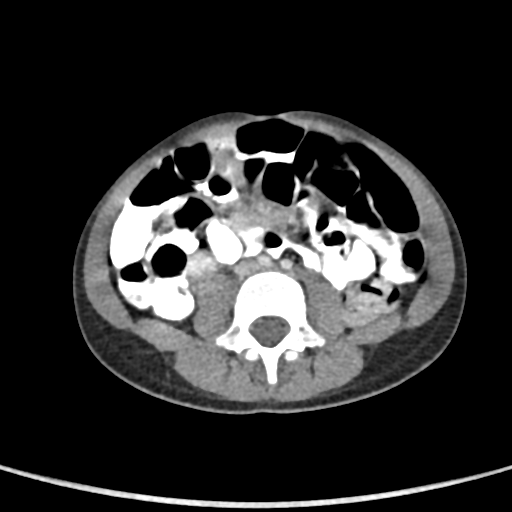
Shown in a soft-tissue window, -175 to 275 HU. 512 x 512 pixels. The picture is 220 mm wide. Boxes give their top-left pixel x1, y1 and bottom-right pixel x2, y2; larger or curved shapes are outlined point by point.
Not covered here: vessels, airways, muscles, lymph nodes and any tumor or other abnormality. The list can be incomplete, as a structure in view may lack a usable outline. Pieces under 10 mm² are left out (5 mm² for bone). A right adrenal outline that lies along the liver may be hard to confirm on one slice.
Pediatric CT, axial slice, 3 y, female, with contrast.
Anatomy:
- Small intestine: outline [268, 117, 282, 118, 361, 142, 402, 179, 419, 211, 427, 254, 425, 272, 417, 282, 399, 286, 373, 270, 338, 290, 321, 273, 306, 267, 293, 255, 276, 260, 267, 254, 258, 254, 210, 273, 192, 289, 187, 280, 190, 257, 175, 241, 164, 241, 143, 257, 117, 267, 113, 265, 109, 253, 112, 227, 130, 191, 150, 168, 178, 146]
- Large intestine: outline [165, 242, 177, 244, 188, 256, 185, 280, 193, 296, 195, 308, 191, 314, 178, 321, 159, 317, 149, 307, 143, 310, 132, 307, 121, 295, 116, 282, 116, 271, 119, 267, 148, 256]; x1=342 y1=272 x2=403 y2=328
- Bones: outline [262, 272, 278, 272, 299, 286, 305, 304, 306, 321, 322, 339, 320, 344, 304, 348, 294, 358, 282, 355, 277, 361, 273, 381, 269, 380, 261, 359, 251, 359, 243, 352, 229, 349, 218, 342, 232, 324, 236, 299, 242, 285, 251, 276] with a hole [263, 315, 280, 316, 289, 325, 287, 335, 273, 347, 261, 345, 249, 331, 251, 323]
- Skin surface: outline [284, 111, 321, 112, 358, 126, 404, 156, 439, 193, 459, 232, 467, 268, 465, 301, 451, 340, 424, 369, 406, 381, 358, 401, 313, 411, 243, 415, 214, 413, 171, 403, 133, 387, 98, 360, 88, 346, 76, 316, 72, 272, 78, 241, 90, 213, 110, 185, 131, 164, 191, 122, 222, 112, 262, 116]